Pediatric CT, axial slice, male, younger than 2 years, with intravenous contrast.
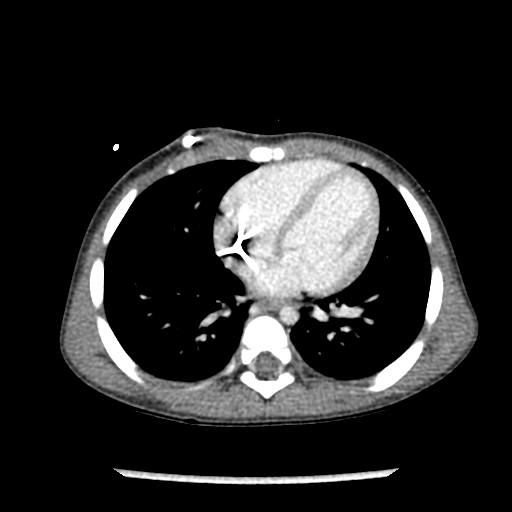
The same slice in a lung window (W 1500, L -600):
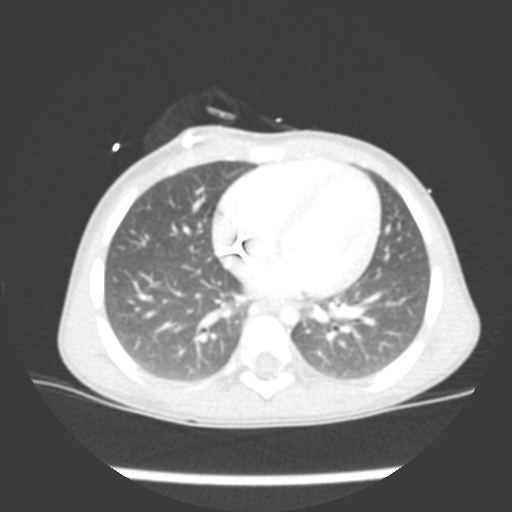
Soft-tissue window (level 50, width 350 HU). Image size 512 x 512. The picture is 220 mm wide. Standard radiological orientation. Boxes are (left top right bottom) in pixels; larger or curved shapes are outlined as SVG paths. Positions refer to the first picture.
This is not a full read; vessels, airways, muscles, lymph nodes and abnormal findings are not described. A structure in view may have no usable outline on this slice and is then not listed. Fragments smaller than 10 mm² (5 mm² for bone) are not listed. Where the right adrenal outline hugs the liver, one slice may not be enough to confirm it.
Anatomy:
Right lung at outline M220 160L243 161L254 166L223 193L211 228L215 255L240 282L242 289L240 293L233 294L231 301H218L219 307L197 324L194 339L204 342L212 337L209 328L215 321L240 310L243 317L239 339L228 360L212 373L184 378L159 375L128 353L110 324L104 301L108 248L132 204L149 187L187 168Z. The heart is at outline M302 158H327L359 171L369 180L378 199L375 242L360 273L331 294L318 297L265 295L239 280L218 255L212 235L214 217L222 196L240 178L265 164Z. The spinal canal is at (255 352 277 377). Esophagus at (260 301 280 311). Left lung: outline M372 173L383 178L399 194L421 234L429 263L427 300L417 333L396 357L363 375H337L309 363L292 340L291 333L298 322L312 319L328 327L325 337L331 341L339 334L349 333L353 329V320L369 325L375 322L367 313L371 297L354 304L343 298L344 292L368 265L380 233V198L370 177Z. Bones at (90 260 103 306); outline M98 318L102 319L107 324L124 352L134 364L133 369L140 381L130 377L111 358L102 342L98 331Z; outline M132 190H135V196L111 236L105 243L103 237L109 219L119 203Z; (222 363 235 375); (241 316 290 363); outline M245 372H251L254 375V377L259 381H275L281 374L284 373H288L293 378V380L270 396L265 397L242 381L241 377Z; (252 148 282 160); outline M420 341L422 343V346L417 359L399 379L384 389L377 391L370 389L375 384L376 377L386 367L399 358L415 343Z; outline M400 186L405 188L410 193L421 208L430 229V240L428 242L424 237L418 223L402 195L400 191Z; (426 268 443 323). Skin surface at outline M203 127L255 133L305 131L334 134L367 144L406 170L427 194L443 223L473 306L477 331L462 361L430 387L382 411L338 421L297 425L222 427L168 420L134 410L84 383L64 358L60 328L74 265L88 225L106 194L132 167L178 136Z.